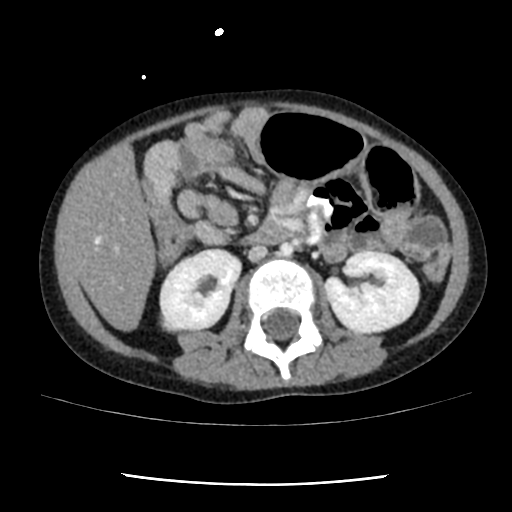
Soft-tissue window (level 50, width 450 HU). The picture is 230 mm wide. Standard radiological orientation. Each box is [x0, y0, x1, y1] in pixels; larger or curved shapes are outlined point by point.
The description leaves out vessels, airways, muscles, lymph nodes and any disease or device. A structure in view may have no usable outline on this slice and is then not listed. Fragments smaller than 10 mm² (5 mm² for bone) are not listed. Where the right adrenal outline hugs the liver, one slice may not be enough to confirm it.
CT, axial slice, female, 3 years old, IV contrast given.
On this slice:
| Label | Position |
|---|---|
| Liver | outline 126,143 132,149 139,194 156,254 153,277 139,322 132,331 115,328 100,313 82,285 74,254 76,224 84,196 97,174 |
| Duodenum | outline 268,222 286,231 289,237 285,241 273,245 240,244 238,242 241,238 253,234 |
| Small intestine | outline 247,106 260,106 267,111 254,137 262,164 253,161 246,141 232,132 231,119 223,125 219,138 234,149 236,164 266,185 265,194 252,193 218,172 207,170 176,186 170,202 159,200 151,179 144,172 147,149 164,140 182,139 186,125 203,120 210,112 228,110 233,119; outline 184,188 193,188 203,194 217,194 233,205 239,217 240,222 238,225 213,224 219,231 230,234 233,237 231,242 224,245 205,246 198,241 195,226 197,220 184,217 176,205 176,196; outline 337,177 347,178 356,187 374,215 384,217 401,212 412,218 431,214 445,224 446,238 425,261 411,259 397,248 393,251 364,248 349,253 339,263 326,264 315,245 308,245 302,237 292,237 286,228 266,218 272,192 279,180 312,185 |
| Large intestine | outline 141,177 149,180 154,197 158,202 171,206 185,224 193,225 195,229 193,239 189,246 167,269 164,269 158,260 158,244 144,203 140,186; outline 279,110 325,116 362,133 368,145 383,142 392,147 411,165 417,176 420,186 417,205 410,214 395,210 378,215 368,205 363,184 354,174 343,173 303,182 271,172 256,137 268,116; outline 446,241 450,242 451,245 451,257 448,268 442,281 439,283 432,283 426,277 423,271 423,267 438,255 439,248 |
| Right kidney | outline 213,248 231,252 241,263 241,271 231,290 227,308 220,319 206,329 180,332 165,328 159,316 159,295 165,278 187,256 |
| Left kidney | outline 361,251 378,251 395,256 409,268 419,283 419,301 413,314 403,323 375,334 356,333 345,327 332,310 325,290 325,282 332,276 339,278 347,287 367,281 364,277 348,276 342,272 345,261 |
| Bones | outline 273,260 293,262 308,275 313,295 309,311 321,338 320,344 313,351 299,355 288,363 290,376 287,379 282,377 280,368 273,360 246,349 244,345 254,316 249,303 250,281 261,266 with a hole 286,306 292,307 303,323 300,327 300,340 282,352 265,341 259,329 259,320 269,309 |
| Skin surface | outline 276,89 320,92 352,102 411,138 454,178 476,214 486,254 483,294 467,324 443,350 412,371 382,385 335,395 294,395 250,403 215,404 129,383 88,364 55,329 40,286 42,231 50,204 64,176 99,138 152,107 199,94 |